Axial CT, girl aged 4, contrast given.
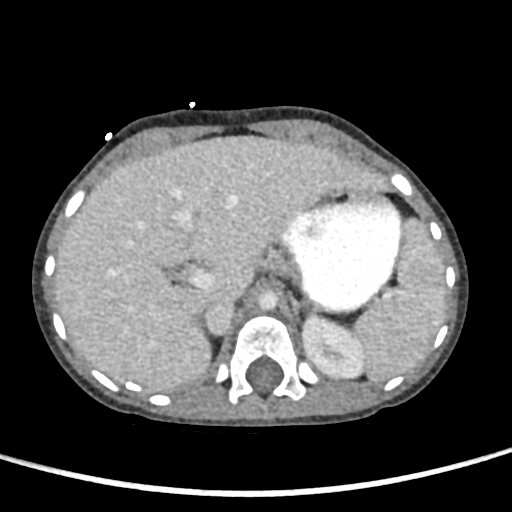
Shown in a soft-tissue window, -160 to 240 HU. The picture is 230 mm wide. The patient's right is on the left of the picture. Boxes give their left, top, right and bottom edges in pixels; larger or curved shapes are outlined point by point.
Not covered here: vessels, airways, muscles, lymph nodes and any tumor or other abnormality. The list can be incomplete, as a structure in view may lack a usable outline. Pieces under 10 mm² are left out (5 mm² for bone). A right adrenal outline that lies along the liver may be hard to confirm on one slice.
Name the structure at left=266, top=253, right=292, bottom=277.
Pancreas.
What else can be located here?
- Liver: outline (238, 136) (286, 139) (330, 147) (380, 171) (389, 178) (391, 185) (386, 188) (329, 189) (286, 215) (259, 253) (254, 277) (245, 292) (204, 310) (201, 330) (212, 352) (206, 372) (190, 383) (163, 392) (143, 392) (125, 387) (82, 357) (69, 337) (56, 289) (56, 264) (62, 236) (92, 189) (117, 168) (166, 146); area 92.5 cm²
- Vertebral canal: outline (262, 357) (268, 357) (272, 359) (280, 366) (283, 371) (283, 375) (279, 383) (270, 391) (261, 391) (254, 388) (246, 378) (246, 372) (252, 363) (258, 358)
- Stomach: outline (345, 190) (373, 191) (391, 201) (400, 216) (402, 246) (393, 273) (369, 302) (351, 313) (330, 314) (319, 310) (304, 297) (294, 267) (287, 256) (272, 244) (271, 238) (279, 226) (299, 209) (323, 196); area 23.7 cm²
- Left adrenal: left=287, top=292, right=308, bottom=324
- Left kidney: outline (312, 312) (339, 322) (359, 337) (365, 354) (365, 368) (360, 375) (351, 379) (331, 379) (324, 376) (311, 363) (304, 351) (301, 332) (305, 320); area 6.4 cm²
- Spleen: outline (406, 218) (423, 224) (433, 240) (445, 276) (446, 313) (429, 349) (417, 363) (388, 379) (376, 380) (367, 373) (366, 345) (353, 325) (385, 292) (398, 285); area 17.2 cm²
- Bone: left=45, top=256, right=54, bottom=275; left=54, top=314, right=65, bottom=338; left=66, top=191, right=83, bottom=216; left=92, top=370, right=117, bottom=390; left=150, top=395, right=169, bottom=405; left=216, top=364, right=227, bottom=381; outline (260, 316) (271, 317) (285, 326) (296, 358) (296, 372) (299, 372) (300, 364) (305, 363) (317, 378) (316, 381) (309, 382) (297, 376) (305, 389) (304, 394) (298, 399) (286, 394) (279, 396) (274, 393) (284, 378) (284, 371) (276, 360) (263, 352) (251, 361) (245, 370) (245, 379) (252, 390) (238, 396) (234, 403) (230, 400) (230, 390) (233, 386) (230, 368) (239, 333) (247, 322); left=385, top=377, right=402, bottom=389; left=392, top=174, right=411, bottom=195; left=430, top=222, right=440, bottom=239; left=434, top=326, right=447, bottom=346; left=446, top=267, right=454, bottom=286
- Body surface (skin): outline (266, 106) (314, 108) (347, 120) (402, 161) (439, 202) (457, 234) (468, 278) (465, 317) (449, 357) (432, 380) (409, 399) (367, 417) (342, 423) (212, 427) (155, 421) (107, 407) (84, 391) (64, 370) (46, 342) (36, 316) (32, 266) (38, 239) (52, 208) (101, 145) (116, 131) (140, 118) (179, 109) (226, 110)